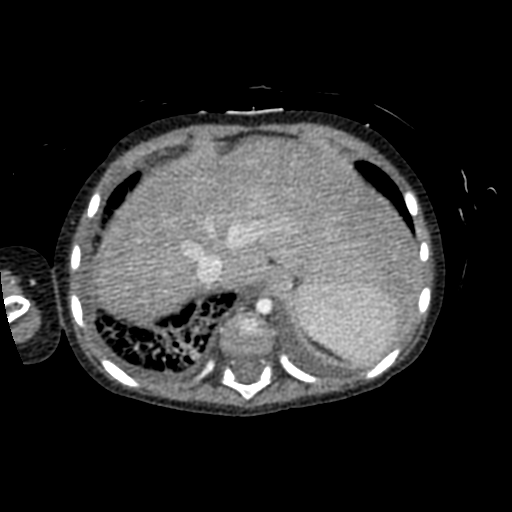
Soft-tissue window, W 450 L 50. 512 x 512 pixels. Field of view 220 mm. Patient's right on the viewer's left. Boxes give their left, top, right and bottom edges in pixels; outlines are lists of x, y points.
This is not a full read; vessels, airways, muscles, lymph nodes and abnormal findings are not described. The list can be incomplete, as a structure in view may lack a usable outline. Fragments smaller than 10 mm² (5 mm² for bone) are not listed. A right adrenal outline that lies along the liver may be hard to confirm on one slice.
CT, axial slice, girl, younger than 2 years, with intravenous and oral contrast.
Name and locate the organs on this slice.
Liver: outline (250, 136) (292, 137) (326, 148) (378, 192) (399, 215) (413, 240) (419, 268) (417, 308) (403, 336) (399, 336) (400, 303) (383, 287) (346, 280) (301, 280) (275, 262) (264, 268) (254, 285) (194, 297) (156, 321) (125, 321) (104, 311) (95, 289) (96, 253) (108, 224) (131, 191) (154, 168) (189, 146) (198, 143) (221, 146)
Right lung: outline (222, 291) (234, 293) (233, 304) (217, 319) (205, 343) (190, 351) (191, 363) (178, 373) (153, 373) (131, 365) (110, 348) (98, 328) (98, 322) (104, 315) (148, 325) (191, 298); outline (139, 170) (144, 173) (141, 182) (115, 213) (112, 219) (104, 227) (102, 223) (103, 209) (109, 194) (120, 182)
Spinal canal: left=231, top=350, right=262, bottom=381
Esophagus: left=264, top=264, right=293, bottom=288
Spleen: outline (310, 282) (373, 286) (395, 301) (399, 309) (397, 331) (378, 360) (369, 365) (354, 363) (329, 349) (304, 329) (295, 307) (295, 292) (300, 285)
Bones: left=4, top=295, right=29, bottom=320; left=71, top=246, right=80, bottom=268; left=71, top=296, right=82, bottom=325; left=88, top=194, right=99, bottom=216; left=102, top=360, right=137, bottom=385; outline (266, 367) (270, 369) (269, 382) (248, 398) (246, 398) (237, 389) (223, 382) (224, 373) (228, 369) (233, 374) (235, 382) (244, 385) (253, 384) (260, 379); outline (282, 356) (285, 356) (292, 365) (302, 372) (313, 377) (315, 380) (305, 381) (291, 374) (284, 367) (281, 361); outline (395, 350) (397, 350) (398, 352) (393, 361) (376, 375) (368, 377) (368, 373) (386, 356); left=405, top=193, right=417, bottom=214; left=419, top=288, right=429, bottom=312; left=420, top=243, right=428, bottom=260
Skin surface: outline (257, 108) (325, 111) (365, 124) (391, 144) (417, 177) (439, 227) (445, 261) (445, 290) (433, 329) (414, 360) (384, 383) (351, 397) (262, 415) (224, 416) (163, 407) (115, 393) (97, 382) (65, 350) (41, 359) (26, 357) (16, 343) (1, 305) (1, 247) (48, 249) (55, 242) (83, 184) (111, 149) (134, 129) (177, 114)